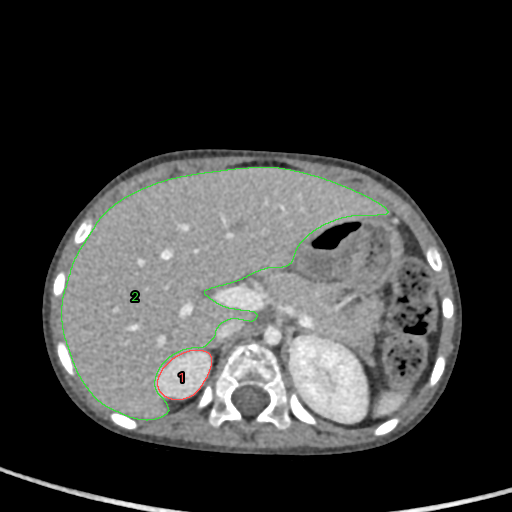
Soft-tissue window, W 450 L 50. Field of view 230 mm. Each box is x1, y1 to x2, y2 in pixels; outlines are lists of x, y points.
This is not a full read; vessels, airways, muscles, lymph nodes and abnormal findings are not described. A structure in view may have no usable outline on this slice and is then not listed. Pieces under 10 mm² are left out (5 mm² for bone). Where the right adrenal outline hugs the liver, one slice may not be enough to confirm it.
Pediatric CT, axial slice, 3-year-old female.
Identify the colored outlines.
1: right kidney
2: liver
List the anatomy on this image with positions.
Vertebral canal: x1=232 y1=385 x2=269 y2=415. The liver is at outline [248, 167, 278, 167, 318, 176, 371, 198, 388, 212, 352, 215, 326, 223, 299, 244, 288, 265, 261, 269, 242, 279, 205, 290, 204, 293, 217, 303, 254, 311, 257, 316, 252, 321, 231, 318, 222, 322, 205, 346, 183, 349, 161, 365, 154, 385, 167, 404, 169, 410, 166, 414, 155, 419, 137, 419, 105, 406, 92, 395, 78, 375, 62, 329, 62, 297, 79, 249, 110, 207, 142, 188, 180, 176]. Spleen at x1=372 y1=390 x2=411 y2=418. The stomach is at outline [360, 217, 383, 218, 392, 223, 402, 237, 397, 261, 374, 292, 363, 293, 338, 279, 312, 279, 294, 266, 299, 249, 318, 230, 340, 220]. The pancreas is at outline [282, 272, 295, 273, 307, 279, 314, 285, 324, 301, 333, 305, 347, 318, 371, 334, 375, 340, 371, 356, 376, 364, 369, 365, 350, 346, 318, 332, 315, 329, 313, 318, 299, 307, 278, 301, 271, 296, 265, 287, 265, 279, 272, 274]. Small bowel at x1=314 y1=281 x2=349 y2=303; x1=344 y1=293 x2=385 y2=335. Large bowel at outline [406, 255, 423, 260, 431, 269, 437, 291, 439, 329, 427, 338, 427, 365, 419, 380, 413, 387, 395, 389, 389, 386, 384, 375, 382, 347, 393, 293, 391, 272]. The right adrenal is at x1=208 y1=340 x2=224 y2=353. Right kidney at x1=157 y1=350 x2=211 y2=399. Left kidney at outline [299, 335, 314, 335, 331, 340, 356, 356, 369, 391, 369, 406, 362, 420, 354, 424, 334, 421, 315, 412, 301, 398, 288, 368, 289, 345]. The bone is at x1=54 y1=275 x2=64 y2=293; x1=58 y1=345 x2=71 y2=371; x1=75 y1=224 x2=90 y2=242; x1=113 y1=414 x2=134 y2=428; outline [252, 344, 273, 356, 285, 396, 287, 398, 294, 396, 297, 399, 313, 419, 311, 423, 301, 420, 293, 413, 289, 415, 289, 422, 283, 428, 270, 421, 261, 421, 259, 416, 269, 405, 270, 396, 260, 387, 246, 387, 232, 392, 230, 399, 239, 413, 237, 419, 226, 419, 218, 424, 211, 421, 212, 403, 201, 404, 205, 390, 209, 388, 213, 391, 216, 388, 229, 358, 238, 348]; x1=377 y1=420 x2=396 y2=434; x1=428 y1=251 x2=441 y2=269; x1=431 y1=358 x2=443 y2=382; x1=442 y1=299 x2=453 y2=316. Body surface (skin) at outline [197, 149, 293, 152, 348, 160, 384, 175, 417, 204, 441, 239, 453, 265, 461, 304, 461, 332, 455, 362, 441, 395, 411, 429, 383, 445, 349, 453, 218, 453, 155, 445, 122, 436, 93, 420, 70, 398, 50, 361, 42, 321, 46, 276, 62, 237, 85, 205, 128, 168, 161, 154].